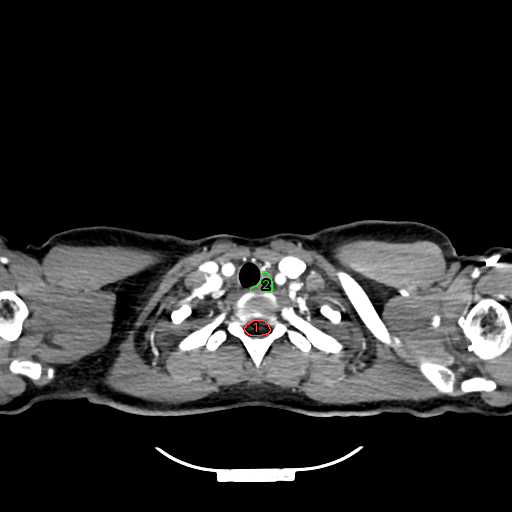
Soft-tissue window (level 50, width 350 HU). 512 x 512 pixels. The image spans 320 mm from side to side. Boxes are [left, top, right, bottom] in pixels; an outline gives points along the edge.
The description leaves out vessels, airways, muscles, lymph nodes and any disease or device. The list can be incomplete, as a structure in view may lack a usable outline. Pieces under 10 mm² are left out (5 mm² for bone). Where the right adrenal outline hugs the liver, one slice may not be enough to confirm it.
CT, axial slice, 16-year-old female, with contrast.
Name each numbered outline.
1: spinal canal
2: esophagus
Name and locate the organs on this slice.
Spinal canal at [244, 320, 270, 335]. Esophagus at outline 264,271 267,272 271,278 272,290 270,292 250,291 250,288 255,286 260,281 261,274; 1.2 cm². The bones are at [0, 291, 27, 340]; [10, 360, 40, 378]; [171, 304, 190, 324]; outline 222,314 223,319 210,333 211,336 218,331 222,331 225,334 225,338 215,349 209,350 205,344 188,350 183,350 180,347 180,344 189,335 212,323; outline 232,322 238,322 243,332 252,339 262,339 267,337 273,331 277,323 280,323 285,326 286,329 279,337 277,337 271,342 259,364 257,365 244,345 244,343 237,336 229,331 228,326; [238, 293, 252, 307]; [238, 310, 249, 320]; [264, 293, 275, 301]; outline 285,308 291,308 296,316 333,338 341,346 340,349 337,352 327,352 316,347 311,342 310,348 306,352 300,349 290,339 289,331 296,332 304,338 306,337 306,335 283,315 282,311; [321, 305, 340, 323]; outline 340,273 348,275 367,296 377,316 387,331 390,340 388,343 378,338 361,318 342,285 338,275; outline 426,362 440,365 450,372 449,373 444,369 440,369 438,371 442,380 446,384 449,382 452,383 451,391 442,391 425,375 421,369 421,366 423,363; [458, 299, 511, 359]; [462, 378, 495, 391]. Skin surface at outline 367,219 426,224 441,232 465,254 478,254 497,247 510,248 510,415 444,413 423,417 382,413 319,417 272,407 237,407 191,415 150,416 84,400 45,401 18,413 1,415 1,236 18,246 31,246 74,228 113,226 185,238 219,234 259,238 280,233 313,232.